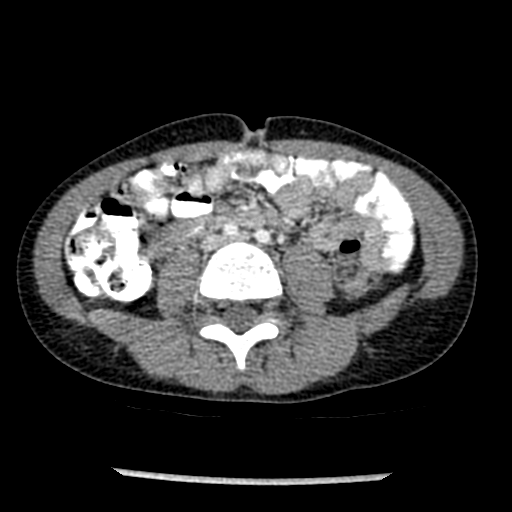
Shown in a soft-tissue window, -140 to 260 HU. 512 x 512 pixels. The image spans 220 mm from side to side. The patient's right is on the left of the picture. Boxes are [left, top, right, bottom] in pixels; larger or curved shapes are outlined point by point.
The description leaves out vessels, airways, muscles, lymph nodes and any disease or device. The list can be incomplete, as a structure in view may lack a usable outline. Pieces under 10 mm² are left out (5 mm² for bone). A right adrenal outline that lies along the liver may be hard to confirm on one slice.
Axial CT, 4 y, female, IV and oral contrast given.
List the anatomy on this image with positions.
- Large intestine: outline 106,195 127,200 137,211 139,244 150,277 148,290 137,297 88,299 72,288 62,267 61,242 64,234 89,201; outline 348,236 356,236 361,240 363,244 361,261 370,275 368,288 355,300 345,299 340,294 331,274 332,249 340,238
- Small intestine: outline 248,149 361,162 385,173 404,196 413,217 412,248 401,268 384,273 367,268 363,262 366,239 358,234 344,235 328,251 321,250 308,237 308,230 323,207 315,208 303,218 294,219 285,214 266,192 251,185 229,187 219,196 215,213 203,229 185,245 164,257 152,259 147,251 149,236 142,228 138,206 112,187 127,176 157,166 205,165
- Bones: outline 233,243 256,245 268,256 279,278 281,292 278,295 232,299 208,297 200,292 200,278 212,256 225,245; outline 266,322 273,324 278,329 278,332 272,338 262,338 253,343 246,353 243,369 240,369 237,366 236,358 225,342 205,337 200,333 201,329 205,326 220,324 236,335 240,336 253,327
- Skin surface: outline 215,113 248,122 302,116 345,126 413,158 455,193 465,207 475,233 477,278 467,320 445,353 420,371 383,385 307,402 246,403 173,397 107,385 65,365 43,346 24,315 16,277 20,242 35,210 65,178 108,150 163,124